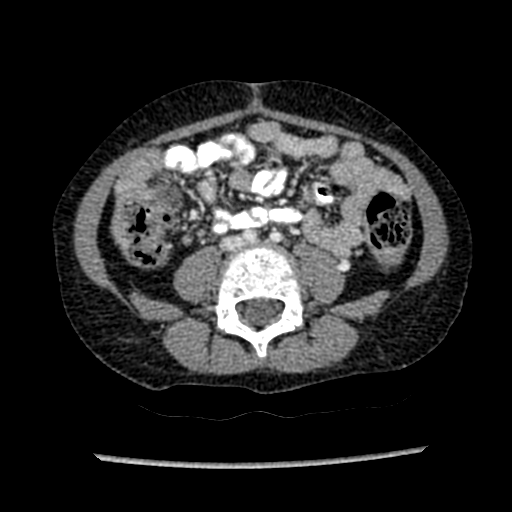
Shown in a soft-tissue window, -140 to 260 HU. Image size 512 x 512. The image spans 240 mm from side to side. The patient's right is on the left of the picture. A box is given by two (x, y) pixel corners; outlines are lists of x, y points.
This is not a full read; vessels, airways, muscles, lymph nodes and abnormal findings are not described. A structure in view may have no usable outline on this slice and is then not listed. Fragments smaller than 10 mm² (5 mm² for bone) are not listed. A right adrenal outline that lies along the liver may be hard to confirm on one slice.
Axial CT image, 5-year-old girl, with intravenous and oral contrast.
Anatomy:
- Large intestine: outline (138, 187) (147, 187) (158, 193) (176, 213) (169, 229) (169, 250) (161, 263) (154, 268) (141, 268) (133, 264) (117, 244) (111, 230) (112, 210) (115, 204) (128, 190); outline (377, 192) (385, 193) (397, 199) (406, 207) (410, 214) (410, 231) (406, 249) (401, 258) (391, 265) (383, 265) (376, 261) (369, 252) (365, 241) (365, 223) (369, 200)
- Small intestine: outline (259, 120) (271, 120) (287, 133) (299, 137) (332, 136) (350, 141) (358, 145) (372, 163) (399, 176) (408, 192) (404, 194) (380, 188) (371, 193) (361, 217) (359, 244) (353, 252) (343, 256) (329, 254) (306, 240) (288, 221) (214, 232) (209, 227) (208, 211) (202, 198) (174, 177) (153, 177) (143, 185) (116, 194) (115, 185) (121, 173) (145, 151) (194, 145)
- Bones: outline (257, 248) (270, 250) (284, 258) (291, 271) (289, 277) (295, 282) (297, 295) (303, 305) (301, 324) (270, 339) (266, 344) (265, 355) (261, 357) (250, 341) (220, 328) (216, 312) (220, 288) (222, 282) (228, 278) (225, 274) (231, 262) (241, 253) with a hole (261, 295) (281, 299) (285, 308) (279, 321) (260, 332) (253, 332) (239, 321) (234, 306) (242, 299)
- Skin surface: outline (208, 80) (304, 80) (336, 88) (388, 117) (436, 163) (465, 210) (472, 238) (472, 264) (461, 309) (434, 349) (414, 363) (394, 371) (357, 375) (292, 391) (264, 394) (212, 386) (149, 389) (111, 370) (85, 346) (66, 315) (58, 285) (52, 242) (53, 217) (58, 201) (89, 155) (124, 119) (172, 90)